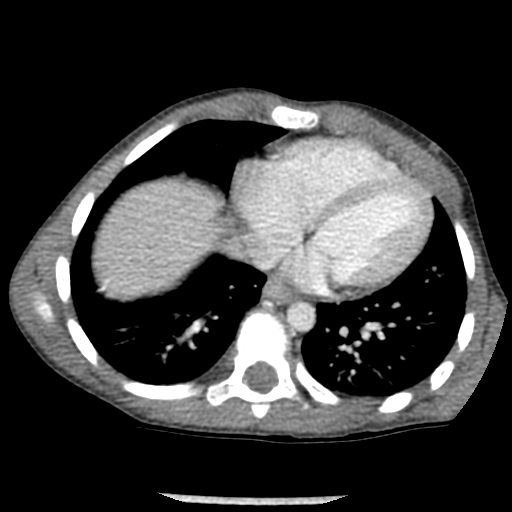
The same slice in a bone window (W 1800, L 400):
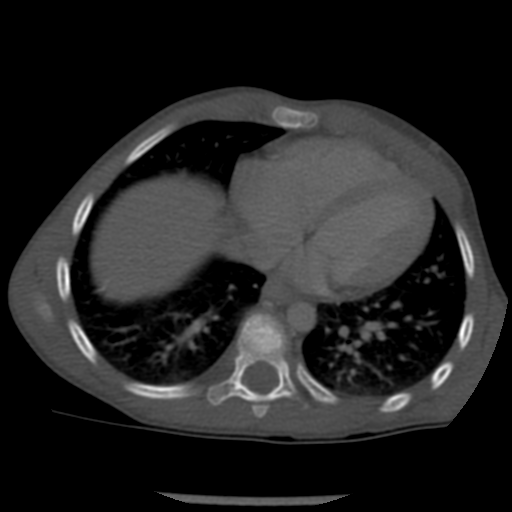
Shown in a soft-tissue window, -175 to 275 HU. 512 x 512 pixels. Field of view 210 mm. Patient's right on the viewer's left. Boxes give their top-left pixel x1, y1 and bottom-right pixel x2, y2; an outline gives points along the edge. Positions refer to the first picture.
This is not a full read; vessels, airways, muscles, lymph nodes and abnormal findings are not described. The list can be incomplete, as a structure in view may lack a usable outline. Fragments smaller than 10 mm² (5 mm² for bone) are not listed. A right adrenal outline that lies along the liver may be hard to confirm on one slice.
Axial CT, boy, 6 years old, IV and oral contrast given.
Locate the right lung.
Outline [208, 119, 253, 121, 278, 127, 283, 133, 243, 156, 224, 188, 181, 172, 142, 181, 121, 192, 104, 212, 94, 232, 90, 266, 96, 290, 106, 299, 120, 303, 160, 296, 179, 286, 213, 255, 247, 264, 261, 272, 265, 281, 257, 302, 243, 314, 233, 339, 212, 366, 188, 380, 147, 383, 111, 365, 86, 334, 72, 298, 72, 255, 95, 204, 117, 176, 176, 130].
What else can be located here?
- Spinal canal: x1=245 y1=363 x2=276 y2=391
- Left lung: outline [438, 211, 446, 216, 453, 231, 465, 284, 461, 320, 442, 358, 419, 379, 397, 383, 372, 367, 362, 356, 360, 348, 373, 340, 384, 341, 386, 332, 398, 324, 391, 320, 361, 318, 353, 330, 343, 323, 336, 329, 334, 360, 328, 365, 332, 367, 342, 359, 341, 367, 324, 380, 314, 376, 306, 364, 302, 345, 320, 320, 320, 308, 344, 303, 358, 304, 365, 312, 378, 308, 380, 303, 375, 296, 400, 277, 424, 251]
- Heart: outline [320, 132, 352, 134, 391, 152, 418, 173, 432, 205, 429, 232, 412, 261, 381, 287, 348, 299, 307, 293, 285, 283, 266, 268, 244, 233, 234, 203, 236, 170, 249, 154, 284, 138]
- Esophagus: x1=274 y1=288 x2=300 y2=305
- Liver: outline [176, 178, 205, 184, 221, 193, 231, 211, 231, 233, 162, 292, 137, 300, 108, 296, 99, 287, 94, 273, 96, 237, 108, 210, 124, 193, 138, 185]
- Bones: x1=38 y1=303 x2=51 y2=317; x1=55 y1=256 x2=69 y2=301; x1=68 y1=319 x2=96 y2=364; x1=71 y1=192 x2=93 y2=235; outline [169, 124, 173, 124, 174, 126, 166, 135, 134, 160, 129, 163, 124, 162, 129, 153, 141, 141]; x1=124 y1=383 x2=195 y2=399; outline [255, 313, 266, 313, 279, 324, 287, 342, 283, 357, 288, 363, 289, 376, 296, 391, 291, 397, 260, 401, 259, 404, 269, 406, 261, 417, 253, 413, 252, 401, 238, 396, 229, 397, 217, 405, 211, 404, 207, 398, 208, 389, 226, 380, 234, 371, 234, 358, 238, 353, 237, 341, 242, 325] with a hole [257, 361, 265, 361, 272, 365, 279, 378, 278, 385, 264, 395, 250, 390, 241, 380, 244, 370]; x1=272 y1=106 x2=317 y2=128; outline [298, 363, 302, 365, 307, 373, 314, 380, 337, 398, 337, 401, 335, 403, 324, 403, 316, 400, 312, 396, 296, 375, 296, 368]; x1=379 y1=392 x2=411 y2=412; x1=430 y1=361 x2=453 y2=389; x1=456 y1=224 x2=474 y2=278; x1=458 y1=313 x2=474 y2=350
- Skin surface: outline [237, 87, 298, 99, 343, 100, 372, 106, 427, 136, 449, 155, 462, 172, 473, 197, 489, 260, 507, 305, 497, 339, 477, 383, 457, 412, 445, 422, 432, 427, 360, 434, 321, 443, 279, 437, 220, 439, 169, 431, 130, 417, 61, 376, 37, 354, 21, 332, 9, 300, 12, 274, 36, 231, 76, 183, 111, 148, 163, 110, 200, 94]